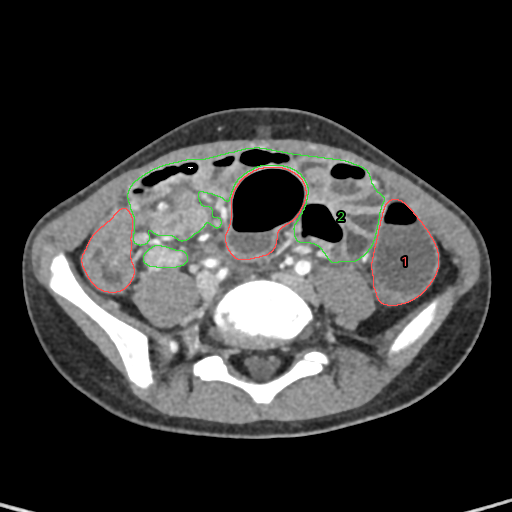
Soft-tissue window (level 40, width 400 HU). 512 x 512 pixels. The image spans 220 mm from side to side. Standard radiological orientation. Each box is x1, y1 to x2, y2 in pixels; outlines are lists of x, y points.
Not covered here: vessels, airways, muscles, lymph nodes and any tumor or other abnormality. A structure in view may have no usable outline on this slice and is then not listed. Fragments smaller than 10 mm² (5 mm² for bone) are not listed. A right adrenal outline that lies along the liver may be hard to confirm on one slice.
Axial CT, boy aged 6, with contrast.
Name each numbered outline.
1: large intestine
2: small intestine
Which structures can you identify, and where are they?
[{"structure": "small intestine", "location": ["outline [254, 147, 340, 159, 366, 169, 374, 187, 384, 197, 375, 237, 368, 251, 355, 261, 331, 262, 317, 245, 297, 241, 293, 228, 306, 203, 308, 188, 299, 173, 282, 165, 261, 165, 248, 171, 235, 183, 228, 201, 200, 191, 201, 204, 211, 207, 212, 215, 220, 218, 219, 227, 207, 222, 198, 232, 182, 241, 149, 230, 147, 243, 134, 243, 134, 217, 127, 193, 135, 180, 165, 164]", "x1=143 y1=245 x2=187 y2=267"]},
{"structure": "large intestine", "location": ["outline [121, 208, 126, 208, 132, 217, 130, 257, 134, 274, 124, 289, 108, 292, 97, 288, 90, 281, 82, 266, 81, 258, 92, 235]", "outline [263, 167, 282, 167, 297, 174, 305, 185, 305, 200, 297, 216, 278, 231, 276, 244, 271, 252, 250, 259, 237, 259, 230, 253, 225, 242, 231, 218, 231, 197, 244, 176]", "outline [391, 199, 401, 200, 413, 211, 429, 232, 438, 252, 438, 268, 430, 284, 414, 299, 397, 305, 383, 304, 378, 300, 371, 269, 382, 212]"]},
{"structure": "bones", "location": ["outline [60, 254, 65, 258, 79, 286, 94, 303, 146, 337, 152, 380, 147, 386, 141, 387, 130, 379, 122, 357, 107, 332, 80, 307, 54, 291, 50, 286, 53, 275, 51, 265, 54, 258]", "x1=170 y1=343 x2=175 y2=349", "outline [314, 351, 321, 353, 327, 360, 321, 364, 321, 370, 317, 373, 300, 377, 289, 383, 278, 391, 268, 403, 258, 403, 248, 392, 237, 385, 221, 380, 203, 380, 194, 373, 194, 365, 199, 361, 210, 356, 218, 356, 226, 367, 228, 374, 232, 377, 246, 383, 262, 385, 285, 375, 299, 361, 303, 360, 306, 354]", "outline [259, 280, 272, 281, 288, 287, 308, 307, 311, 318, 293, 337, 282, 338, 259, 333, 250, 335, 236, 329, 234, 323, 228, 320, 229, 315, 226, 312, 221, 314, 224, 326, 217, 323, 215, 318, 217, 308, 225, 295, 242, 284]", "outline [433, 303, 435, 303, 435, 307, 433, 310, 432, 318, 423, 331, 413, 341, 397, 350, 393, 350, 392, 346, 403, 330, 421, 312]"]},
{"structure": "skin surface", "location": ["outline [246, 107, 297, 109, 344, 126, 441, 192, 478, 229, 490, 265, 489, 304, 482, 328, 458, 368, 437, 388, 411, 405, 356, 425, 297, 437, 238, 439, 171, 433, 131, 423, 106, 411, 72, 386, 42, 349, 28, 315, 22, 279, 24, 249, 37, 222, 57, 204, 170, 130, 206, 114]"]}]